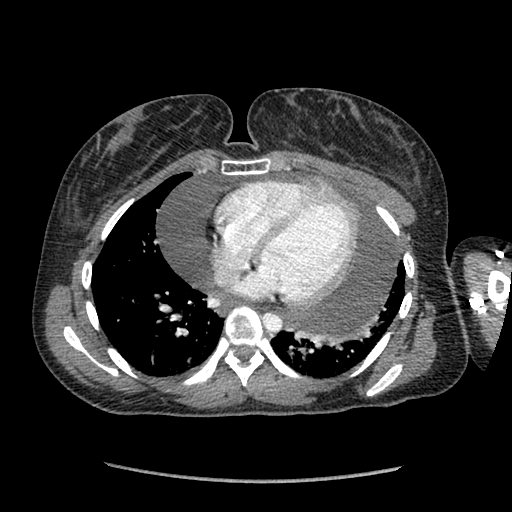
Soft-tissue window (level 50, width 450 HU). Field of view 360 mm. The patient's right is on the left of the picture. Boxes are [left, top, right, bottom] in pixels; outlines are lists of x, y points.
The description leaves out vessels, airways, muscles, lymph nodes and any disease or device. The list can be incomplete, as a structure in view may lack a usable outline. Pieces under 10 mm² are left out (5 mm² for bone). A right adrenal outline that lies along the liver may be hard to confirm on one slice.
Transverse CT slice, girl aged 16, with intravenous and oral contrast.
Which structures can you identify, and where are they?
| Label | Position |
|---|---|
| Spinal canal | [233, 345, 253, 359] |
| Right lung | outline 178,174 187,175 155,209 152,243 172,271 202,294 205,307 221,321 221,330 215,346 203,359 195,362 190,355 183,365 179,364 174,370 170,368 168,372 156,373 151,369 156,364 152,350 149,353 150,364 140,368 109,339 98,316 92,290 92,271 108,236 126,211 with a hole 154,292 160,293 161,300 176,310 189,299 196,304 184,312 182,320 188,323 190,331 187,338 178,339 170,334 166,321 159,326 155,324 161,313 152,297 |
| Left lung | outline 400,265 405,271 405,285 399,309 388,328 365,357 350,369 334,377 314,378 293,369 274,351 271,340 281,331 291,332 296,339 306,339 316,347 326,345 337,348 349,340 360,340 369,336 384,308 |
| Heart | outline 273,175 303,175 322,180 349,200 357,216 357,249 347,273 331,293 309,305 279,307 236,297 217,285 208,262 205,225 215,199 237,182 |
| Esophagus | [220, 299, 236, 313] |
| Right breast | outline 192,93 217,96 229,107 232,125 226,140 219,145 190,151 147,177 102,212 82,240 69,244 59,241 52,227 54,204 64,176 83,146 102,127 130,110 162,98 |
| Left breast | outline 284,87 346,92 371,100 404,120 425,141 439,165 446,194 443,213 437,217 424,215 392,184 362,169 300,151 266,152 259,149 247,129 250,106 262,93 |
| Bones | outline 66,326 69,326 73,330 79,338 84,349 98,363 108,367 115,368 117,370 117,375 112,375 93,362 83,352 70,345 63,335 63,331; [81, 262, 91, 288]; outline 86,302 90,302 95,310 98,321 97,329 92,325 87,316 85,307; outline 131,199 133,199 133,201 120,215 107,235 102,239 101,233 105,224 123,204; outline 110,348 115,350 124,359 130,370 135,375 135,377 126,373 115,364 108,353 108,350; [177, 328, 186, 334]; outline 222,338 225,338 229,344 226,350 217,361 213,373 204,381 192,384 186,383 185,382 187,379 199,371 206,364 213,355; [218, 158, 267, 175]; outline 243,307 249,308 257,315 262,329 261,336 268,341 269,345 277,357 296,374 295,377 288,376 280,372 257,345 251,346 245,343 235,344 230,341 230,337 226,333 225,329 226,320 234,310 238,310 with a hole 237,314 244,315 248,320 246,323 244,321 243,323 253,332 247,338 237,338 234,336 235,324 232,322 232,320; outline 231,350 234,351 233,354 239,360 238,364 242,367 245,367 250,364 250,358 255,353 256,350 258,350 263,356 263,361 250,374 245,385 242,384 238,375 225,361 228,352; outline 389,332 389,339 380,354 363,370 355,375 352,375 363,364 365,359 377,343; outline 396,364 401,365 401,371 393,381 382,390 372,395 368,395 368,390 377,383 391,367; outline 378,206 385,209 394,219 398,225 398,235 391,230 377,212 376,208; outline 409,292 412,296 412,302 407,314 402,318 399,315 400,307 404,297; [403, 253, 414, 277]; [487, 270, 509, 299] |
| Skin surface | outline 278,88 338,90 361,96 394,112 421,136 439,165 447,195 449,240 456,244 468,238 488,236 511,243 510,297 488,359 468,367 451,387 436,395 395,405 356,407 333,413 221,417 120,415 83,401 48,369 40,356 32,329 32,303 44,233 68,165 84,143 112,119 136,106 168,96 217,95 227,103 231,112 234,135 242,138 246,134 246,116 253,102 263,93 |